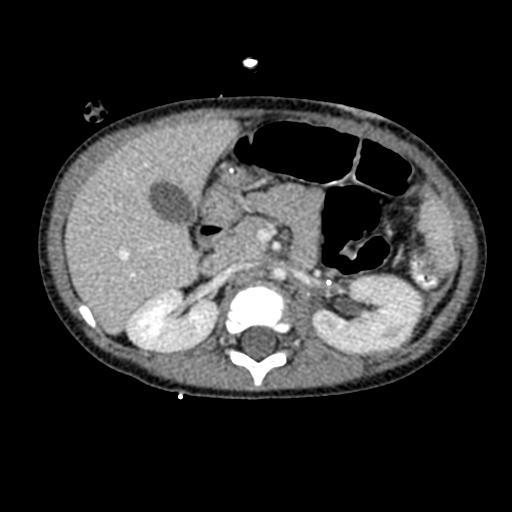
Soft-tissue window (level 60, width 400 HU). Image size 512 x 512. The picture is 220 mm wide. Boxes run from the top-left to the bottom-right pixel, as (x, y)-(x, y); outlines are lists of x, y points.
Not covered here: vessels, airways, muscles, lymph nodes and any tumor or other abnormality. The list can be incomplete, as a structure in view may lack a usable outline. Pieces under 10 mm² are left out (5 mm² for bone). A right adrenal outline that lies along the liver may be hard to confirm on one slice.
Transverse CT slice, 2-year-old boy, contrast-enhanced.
On this slice:
Spinal canal: outline (256, 325) (268, 327) (275, 336) (275, 345) (273, 350) (264, 357) (259, 358) (255, 358) (249, 355) (242, 346) (243, 333) (249, 327)
Liver: outline (215, 118) (237, 120) (241, 129) (211, 166) (197, 203) (180, 182) (166, 176) (153, 177) (144, 194) (149, 209) (160, 222) (188, 230) (198, 276) (189, 285) (168, 286) (150, 294) (130, 311) (119, 333) (109, 334) (100, 326) (92, 309) (80, 298) (70, 280) (64, 233) (74, 197) (88, 176) (133, 138) (158, 128)
Gallbladder: outline (155, 179) (167, 179) (173, 181) (188, 192) (192, 197) (197, 210) (196, 219) (192, 224) (188, 226) (170, 225) (162, 221) (154, 213) (147, 200) (147, 189) (149, 184)
Spleen: outline (425, 183) (444, 203) (452, 217) (452, 242) (455, 253) (455, 265) (449, 272) (442, 272) (438, 269) (426, 243) (424, 233) (417, 226) (422, 191)
Stomach: outline (227, 163) (242, 167) (246, 171) (248, 177) (247, 182) (240, 185) (236, 190) (235, 200) (241, 215) (231, 224) (208, 219) (202, 217) (200, 214) (200, 201) (202, 196) (217, 176) (219, 167) (222, 164)
Pancreas: outline (249, 215) (258, 216) (270, 223) (269, 225) (260, 228) (256, 232) (256, 238) (259, 243) (259, 246) (257, 248) (242, 246) (229, 246) (217, 248) (215, 246) (224, 236)
Duodenum: outline (203, 219) (222, 224) (228, 227) (227, 231) (209, 248) (200, 246) (196, 241) (196, 227) (199, 222); outline (228, 248) (246, 248) (261, 251) (264, 253) (264, 256) (262, 258) (234, 259) (213, 275) (208, 277) (203, 276) (199, 270) (201, 260) (206, 255) (212, 252)
Small intestine: outline (280, 182) (308, 184) (322, 189) (317, 216) (317, 255) (315, 265) (311, 269) (303, 269) (288, 262) (287, 253) (291, 231) (287, 226) (264, 213) (247, 211) (244, 208) (243, 199) (248, 192) (265, 192) (270, 186)
Large intestine: outline (284, 117) (325, 122) (374, 138) (398, 150) (415, 165) (417, 184) (410, 195) (402, 199) (381, 195) (391, 224) (393, 248) (388, 260) (378, 269) (340, 277) (320, 267) (322, 185) (260, 173) (224, 155) (226, 148) (242, 132) (267, 120); outline (414, 244) (419, 244) (427, 250) (435, 268) (443, 278) (438, 288) (433, 291) (424, 292) (416, 284) (410, 273) (408, 267) (408, 250)
Right kidney: outline (168, 288) (175, 288) (183, 294) (182, 305) (173, 312) (180, 321) (186, 317) (189, 308) (196, 301) (206, 298) (213, 300) (218, 308) (218, 316) (213, 328) (201, 342) (182, 351) (164, 353) (138, 347) (126, 333) (130, 315) (143, 302)
Left kidney: outline (372, 274) (394, 274) (413, 286) (423, 298) (422, 314) (407, 341) (395, 351) (383, 355) (343, 353) (316, 334) (311, 321) (312, 313) (324, 309) (349, 321) (358, 317) (363, 309) (377, 310) (376, 305) (356, 301) (348, 292) (351, 281) (358, 276)
Skeleton: (79, 306)-(95, 326); outline (257, 286) (263, 286) (273, 290) (281, 297) (283, 308) (276, 322) (278, 324) (287, 324) (288, 328) (285, 331) (278, 331) (268, 325) (256, 324) (250, 325) (241, 331) (231, 333) (227, 328) (226, 322) (229, 319) (228, 313) (231, 310) (230, 305) (232, 301) (239, 292); outline (231, 351) (242, 353) (258, 363) (273, 354) (283, 353) (285, 355) (285, 362) (282, 365) (272, 367) (268, 370) (262, 378) (261, 382) (258, 385) (256, 385) (250, 371) (243, 365) (238, 365) (231, 360)
Outer skin contour: outline (216, 96) (300, 98) (366, 110) (404, 127) (446, 163) (478, 210) (485, 233) (486, 263) (481, 290) (471, 315) (439, 355) (399, 380) (362, 391) (287, 399) (224, 399) (181, 395) (145, 384) (105, 365) (72, 336) (50, 303) (38, 257) (42, 210) (58, 171) (86, 139) (132, 113) (179, 100)